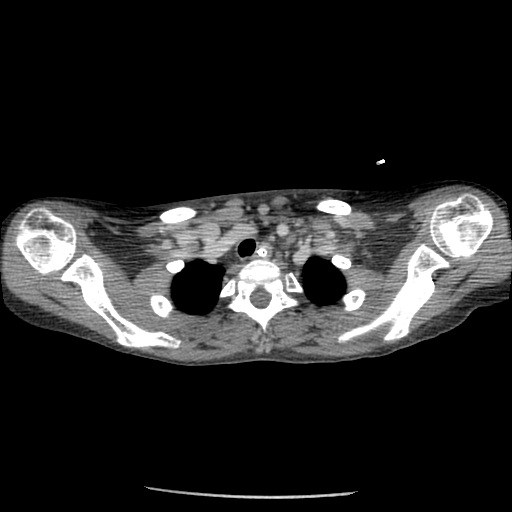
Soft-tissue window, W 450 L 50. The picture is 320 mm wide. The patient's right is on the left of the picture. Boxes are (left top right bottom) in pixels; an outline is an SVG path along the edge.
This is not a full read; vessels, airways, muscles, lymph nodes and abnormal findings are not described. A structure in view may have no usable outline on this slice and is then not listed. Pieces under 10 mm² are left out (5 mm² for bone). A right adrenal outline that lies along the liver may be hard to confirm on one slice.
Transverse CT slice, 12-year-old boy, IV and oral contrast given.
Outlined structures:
[{"structure": "spinal canal", "location": ["(250 288 271 308)"]},
{"structure": "right lung", "location": ["(172 260 224 314)"], "area": "8.5 cm²"},
{"structure": "left lung", "location": ["(303 257 345 304)"], "area": "6.0 cm²"},
{"structure": "esophagus", "location": ["(254 241 271 258)"]},
{"structure": "bones", "location": ["outline M32 208L47 209L53 216L70 224L75 232L74 252L71 258L57 270L47 273L40 272L27 260L16 244V239L22 231L20 226L23 218Z", "outline M84 254L89 256L101 270L105 292L113 308L121 317L147 332H163L178 340V345L176 347L169 345L133 346L120 343L113 328L85 302L81 286L77 282L61 279L63 273Z", "(151 295 171 317)", "(160 207 195 223)", "(166 259 183 273)", "(220 280 235 296)", "outline M254 260H266L273 263L278 268L279 275L277 277L281 281L282 291L296 302L294 305L284 307L276 312L267 321L265 328L245 312L235 311L229 306L238 294L240 272Z with a hole M258 286L263 287L270 294L269 303L265 308H256L249 300L250 293Z", "(286 273 301 291)", "(317 199 350 216)", "(332 254 350 269)", "outline M422 244L443 258L448 265L439 267L431 273L434 290L411 318L407 333L401 337L385 339L393 325V322L389 320L363 333L345 340H339V337L346 332L370 324L390 306L407 279V266L410 258Z", "(343 289 364 310)", "outline M466 195L483 204V207L491 215L492 225L489 233L476 251L467 257L462 255L454 257L446 254L434 242L430 231V220L439 205L455 201L460 196Z"]},
{"structure": "skin surface", "location": ["outline M440 180L474 182L495 193L506 206L510 214V293L501 301L474 311L439 335L385 355L328 363L248 361L214 365L175 364L124 353L32 325L14 314L1 297V222L16 208L36 198L64 196L146 206L263 190H385Z"]}]